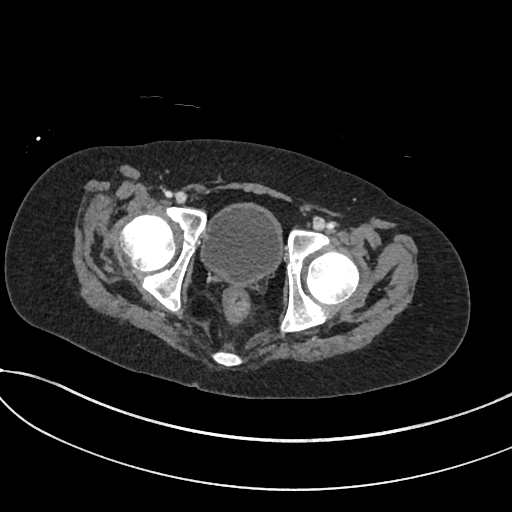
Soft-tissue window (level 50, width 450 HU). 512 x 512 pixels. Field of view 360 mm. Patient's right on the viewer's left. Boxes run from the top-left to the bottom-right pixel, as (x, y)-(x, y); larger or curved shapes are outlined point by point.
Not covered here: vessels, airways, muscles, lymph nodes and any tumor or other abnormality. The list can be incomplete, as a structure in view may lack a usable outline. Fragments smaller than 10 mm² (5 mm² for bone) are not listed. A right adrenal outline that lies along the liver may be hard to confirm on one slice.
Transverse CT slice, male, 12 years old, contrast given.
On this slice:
Urinary bladder: outline (241, 202) (259, 204) (275, 216) (282, 233) (282, 255) (277, 267) (268, 275) (250, 284) (237, 286) (204, 265) (201, 249) (210, 220) (222, 209)
Rectum: (222, 286)-(251, 325)
Right femoral head: outline (142, 215) (156, 215) (162, 218) (170, 226) (175, 239) (175, 253) (173, 257) (166, 265) (154, 271) (141, 271) (134, 268) (120, 248) (119, 240) (123, 227) (134, 218)
Left femoral head: (306, 251)-(359, 305)
Other bones: outline (169, 208) (188, 208) (198, 210) (205, 215) (205, 226) (193, 245) (193, 252) (181, 281) (179, 305) (175, 310) (166, 307) (142, 285) (147, 276) (171, 268) (178, 260) (182, 251) (184, 231) (168, 215) (166, 211); (215, 353)-(239, 365); outline (294, 230) (315, 232) (323, 235) (328, 240) (325, 245) (303, 258) (299, 273) (302, 291) (321, 308) (325, 318) (321, 323) (307, 328) (286, 331) (282, 328) (282, 323) (288, 308) (290, 295) (288, 238)
Skin surface: outline (195, 139) (250, 142) (309, 156) (373, 184) (432, 222) (457, 252) (469, 290) (469, 320) (455, 352) (431, 373) (384, 389) (320, 399) (242, 400) (220, 397) (130, 371) (23, 319) (10, 300) (2, 273) (2, 258) (16, 213) (37, 179) (62, 158) (87, 148)